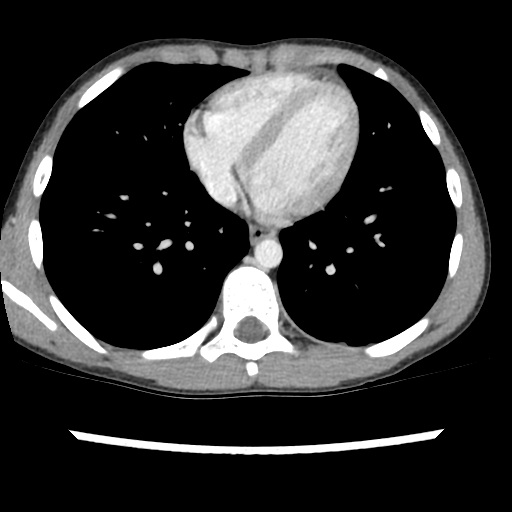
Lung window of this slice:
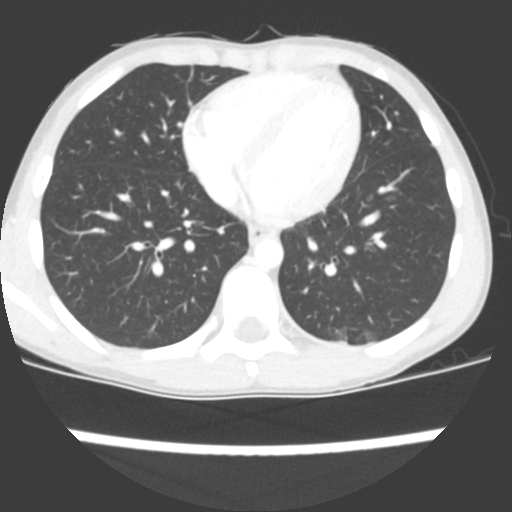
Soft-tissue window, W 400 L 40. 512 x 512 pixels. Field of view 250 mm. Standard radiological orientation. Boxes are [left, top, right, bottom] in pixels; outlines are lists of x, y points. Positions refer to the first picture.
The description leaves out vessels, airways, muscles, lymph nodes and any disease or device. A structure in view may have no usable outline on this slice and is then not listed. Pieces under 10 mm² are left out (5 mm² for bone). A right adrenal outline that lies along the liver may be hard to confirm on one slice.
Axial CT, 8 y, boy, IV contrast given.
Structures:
The right lung is at outline 153,62 172,66 228,66 243,71 242,75 222,83 194,105 189,101 189,112 177,125 181,129 187,168 216,204 245,224 249,246 223,276 215,304 197,329 180,341 144,349 115,345 97,337 62,302 44,267 40,208 52,175 58,143 73,118 123,76 with a hole 98,209 112,211 118,219 109,220 97,214 with a hole 165,237 171,237 173,244 156,252 155,246 with a hole 187,239 194,243 191,252 183,247 with a hole 134,241 142,241 146,247 135,250 130,245 with a hole 156,256 164,266 160,276 151,271; 95.8 cm². Heart at outline 282,70 343,88 355,104 358,129 345,175 329,200 318,210 289,225 273,226 258,223 229,209 210,194 188,160 184,127 194,109 219,88 243,77; 49.4 cm². The spinal canal is at outline 248,316 252,316 257,319 261,325 262,333 261,338 258,341 245,342 241,340 239,336 240,326 243,320. The esophagus is at [250, 226, 276, 244]. Left lung: outline 343,64 386,82 413,109 441,159 447,195 455,214 447,271 435,300 416,321 398,333 361,345 352,345 343,339 329,341 305,331 287,311 278,286 278,271 284,259 280,233 326,210 342,188 358,150 360,109 340,72 339,67 with a hole 389,183 394,187 392,190 382,194 377,190 with a hole 375,211 378,218 364,226 361,221 with a hole 377,231 382,233 384,248 371,239 with a hole 309,237 318,246 315,251 307,246 with a hole 331,261 336,265 336,272 328,276 323,269; 69.9 cm². Bones at outline 3,281 10,283 15,288 25,294 56,325 55,329 51,330 29,310 15,302 3,290; outline 33,220 35,220 39,224 41,232 42,258 39,267 34,263 32,259 28,242 28,229; outline 46,156 48,156 51,159 51,171 47,183 42,192 39,195 35,195 33,191 33,179 40,162; outline 51,296 53,296 72,317 90,334 105,351 104,352 99,352 91,348 68,329 52,307 50,302; outline 115,69 120,70 120,73 117,77 97,95 85,104 80,106 79,102 84,93 99,79; outline 212,318 215,318 216,320 215,325 205,334 202,341 192,355 161,359 148,359 144,357 143,353 146,351 171,346 185,340 206,326 212,320; outline 241,267 256,268 268,277 278,306 277,331 290,343 292,351 271,351 257,359 225,352 211,362 202,356 200,349 222,329 225,319 224,284 228,276 with a hole 247,315 254,315 269,328 271,333 266,339 245,343 233,335 236,324; [246, 362, 257, 375]; outline 423,319 427,320 425,328 409,343 392,354 385,356 371,356 366,351 368,348 396,336; [375, 69, 386, 78]; [420, 111, 440, 144]; outline 450,169 453,169 460,179 462,201 459,206 457,206 453,202 448,191 446,179 447,173; [449, 234, 462, 275]. Skin surface at outline 302,37 350,42 390,59 423,87 451,128 477,183 489,231 489,280 481,306 469,325 449,343 394,375 352,389 312,396 165,395 77,371 46,359 21,344 1,303 1,211 36,132 68,86 100,60 137,42 190,38 257,44.